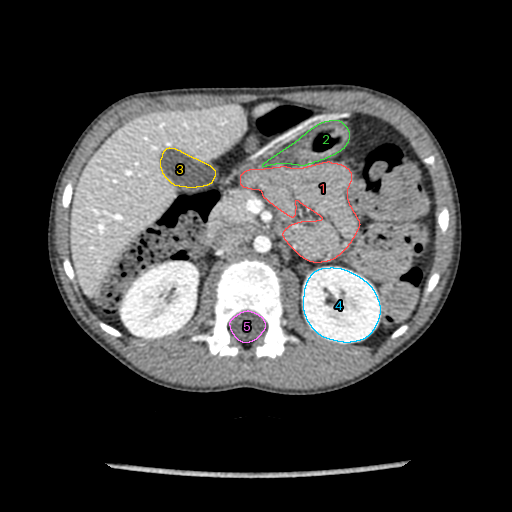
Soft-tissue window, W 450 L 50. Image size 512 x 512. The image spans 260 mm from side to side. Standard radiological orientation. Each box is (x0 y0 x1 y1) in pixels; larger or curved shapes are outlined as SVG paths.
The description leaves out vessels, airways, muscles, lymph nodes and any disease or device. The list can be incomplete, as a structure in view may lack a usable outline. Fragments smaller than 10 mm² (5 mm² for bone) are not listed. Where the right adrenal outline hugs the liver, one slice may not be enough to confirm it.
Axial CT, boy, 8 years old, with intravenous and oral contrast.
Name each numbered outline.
1: small bowel
2: stomach
3: gallbladder
4: left kidney
5: vertebral canal
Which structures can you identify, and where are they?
[{"structure": "liver", "location": ["outline M234 106L242 107L247 118L238 139L221 153L204 157L169 144L159 150L157 166L170 185L169 198L123 246L95 290L84 292L74 265L70 226L73 199L87 164L114 134L144 116Z", "(252 101 280 117)"]},
{"structure": "large bowel", "location": ["outline M215 185L223 187L225 193L214 208L205 251L193 259L167 260L144 270L128 285L118 317L108 321L98 316L93 307L97 291L128 246L164 209L177 190H198Z", "outline M285 103L315 106L322 108L323 110L287 130L256 152L247 155L243 150L242 144L244 134L249 125L253 121L258 120L276 107Z", "outline M379 139L395 140L410 151L426 180L432 202V235L425 283L409 318L397 325H387L382 321L383 299L376 283L342 261L364 226L351 198L356 170L367 149Z"]},
{"structure": "right kidney", "location": ["outline M169 263H185L197 272L193 311L184 324L172 331L155 336L137 335L127 327L122 316L126 297L138 278Z"]},
{"structure": "gallbladder", "location": ["(160 147 215 187)"]},
{"structure": "duodenum", "location": ["outline M226 194L228 195L229 203L236 209L237 214L235 218L223 223L212 234L217 209Z"]},
{"structure": "vertebral canal", "location": ["(229 310 265 342)"]},
{"structure": "pancreas", "location": ["outline M234 189L247 190L255 194V197H251L246 201V208L252 217L250 219H244L240 214L238 206L232 201L230 193Z"]},
{"structure": "small bowel", "location": ["outline M327 161L341 164L351 172L347 198L360 224L351 242L339 255L327 261L313 262L300 256L282 233L291 224L322 218L297 200L295 215H287L264 198L260 190L243 187L240 175L249 169L302 168Z"]},
{"structure": "stomach", "location": ["outline M329 120L341 121L349 131L348 142L340 151L324 159L305 165L276 163L262 166L264 162L293 143L308 130L321 122Z"]},
{"structure": "left kidney", "location": ["outline M330 267L341 268L359 276L372 287L377 296L380 305L379 318L372 332L363 339L343 342L323 337L306 319L303 310L306 282L314 271Z"]},
{"structure": "bone", "location": ["(62 184 71 206)", "(64 260 73 278)", "(100 323 119 336)", "outline M245 260L262 262L271 268L278 279L277 297L281 306L279 326L286 339L281 354L273 358L256 354V349L265 342L269 324L259 313L249 308L236 312L226 324L230 337L227 345L237 348L235 355L221 356L218 352L213 354L204 338L193 339L197 336L213 335L216 321L215 306L218 302L217 289L222 274L232 265Z", "(392 326 407 337)", "(427 273 438 291)", "(438 209 448 230)"]},
{"structure": "body surface (skin)", "location": ["outline M317 84L362 86L395 98L424 122L441 147L457 191L461 242L453 283L438 314L416 341L387 364L353 384L322 393L295 395L248 388L185 391L160 385L137 374L81 328L67 308L52 272L48 251L50 206L56 181L73 146L102 111L132 94L193 87Z"]}]